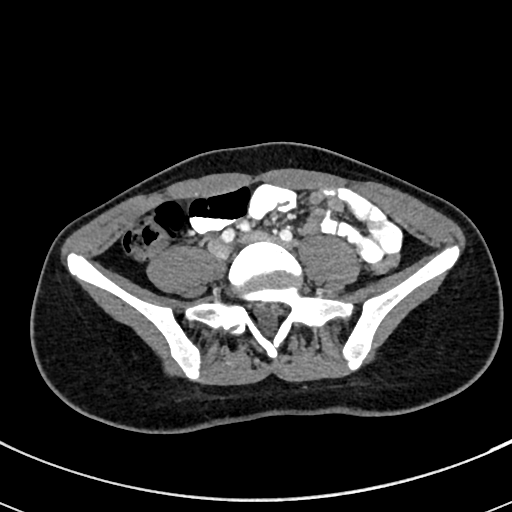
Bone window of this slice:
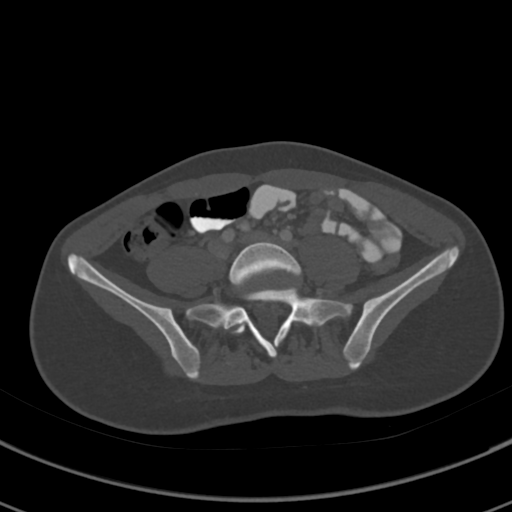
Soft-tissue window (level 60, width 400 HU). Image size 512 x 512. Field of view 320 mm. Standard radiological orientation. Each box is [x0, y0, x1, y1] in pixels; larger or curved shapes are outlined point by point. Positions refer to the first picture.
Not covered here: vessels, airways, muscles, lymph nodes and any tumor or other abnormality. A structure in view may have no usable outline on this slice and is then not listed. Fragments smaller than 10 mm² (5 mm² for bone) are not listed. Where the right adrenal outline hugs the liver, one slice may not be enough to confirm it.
Axial CT, female aged 16, contrast given.
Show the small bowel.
Outline 256,181 293,190 296,193 297,207 287,212 275,209 261,220 244,216 219,231 199,234 193,229 186,209 190,200 228,192; outline 324,187 348,189 381,209 402,234 403,240 399,250 368,263 357,254 344,236 333,234 301,236 297,229 310,214 309,195 312,191 with a hole 324,198 328,201 325,210 318,207 with a hole 345,207 368,227 369,233 366,236 362,236 347,223 330,218 332,211 342,211.
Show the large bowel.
Outline 167,200 177,202 184,211 184,222 177,237 161,252 147,261 138,262 131,259 126,255 121,246 121,236 138,218; outline 395,252 399,253 399,264 395,269 382,275 375,275 369,271 369,264 377,263 381,261 386,255.
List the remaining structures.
Bone: outline 72,253 81,256 102,275 129,294 150,304 170,308 176,323 199,352 198,376 191,378 186,375 172,356 165,336 141,312 110,291 73,274 67,263 67,258; outline 290,287 295,288 301,298 319,297 349,303 352,306 351,312 344,316 334,316 319,326 293,321 286,335 275,348 275,357 268,354 247,324 242,332 235,333 238,327 236,324 227,329 221,325 213,327 199,319 190,319 186,315 188,308 200,304 218,303 227,307 240,306 261,335 272,344 280,326 292,310 291,306 283,301 251,300 244,296 262,289; outline 260,241 269,241 277,244 293,256 301,269 299,275 294,275 285,270 274,270 252,276 242,285 237,286 233,284 230,281 229,272 234,259 246,246; outline 454,246 459,251 453,264 415,287 384,316 374,332 370,348 365,357 358,367 351,369 348,365 349,361 344,356 343,349 362,314 364,303 394,288 443,251
Body surface (skin): outline 266,142 310,144 343,154 418,186 446,200 467,216 489,249 503,302 501,337 486,369 469,386 447,399 408,413 377,417 277,415 185,433 154,434 108,425 66,404 42,377 30,339 34,294 44,260 57,236 86,212 182,160 211,150